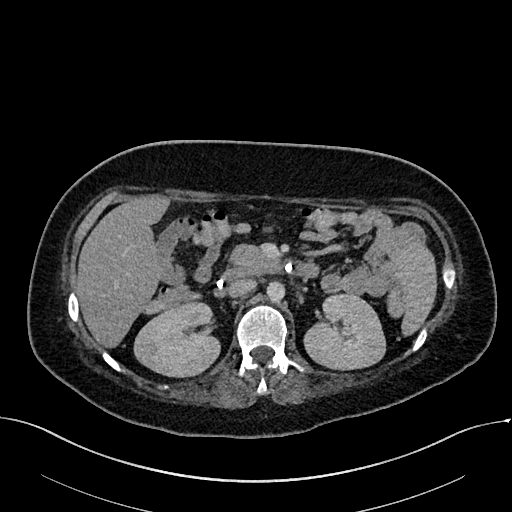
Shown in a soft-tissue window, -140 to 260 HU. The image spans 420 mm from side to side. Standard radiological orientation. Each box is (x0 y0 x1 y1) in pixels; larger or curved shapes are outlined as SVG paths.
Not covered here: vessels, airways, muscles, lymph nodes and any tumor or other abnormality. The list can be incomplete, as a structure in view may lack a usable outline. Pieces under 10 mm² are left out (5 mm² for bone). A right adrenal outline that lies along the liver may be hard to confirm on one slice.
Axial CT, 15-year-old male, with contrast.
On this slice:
| Organ or tissue | Where |
|---|---|
| Liver | outline M154 197L169 200L162 216L149 226L154 241L157 285L121 340L113 347H105L92 334L80 307V253L91 231L109 212L127 202Z |
| Right kidney | outline M193 301L203 302L211 309V320L195 326L192 332L219 341L221 348L215 361L200 373L189 377L163 375L140 363L134 354L133 345L143 326L163 312Z |
| Large bowel | outline M181 284L187 285L190 290L201 293L204 298L183 301L156 313H142L144 307L156 298L160 286L176 287Z; (193 229 201 244); outline M213 210H223L227 215L226 219L224 221L212 225H202L200 222L202 216Z; (266 212 272 216); outline M303 207H321L327 208L331 211L340 212L355 211L357 212L358 217L354 225H350L343 221H340L330 227H325L313 223L302 216L300 214V211Z; outline M377 213L384 214L391 219L392 226L389 229L379 227L375 224L373 218Z; outline M396 285L400 287L403 293L404 310L399 317L393 318L387 312V299L388 294Z |
| Small bowel | outline M183 216L191 217L195 221L196 226L188 239H180L177 242L169 256V261L171 263L175 262L181 265L186 270L187 275L182 283L168 284L160 280L156 243L166 227L176 218Z; outline M239 222L248 223L251 228L250 232H235L221 241L219 243L220 254L211 265L210 279L206 283H199L193 277L192 272L193 268L200 262L207 249L203 244V236L201 231L205 228H209L221 223L232 224Z; (262 225 275 233); outline M306 222L321 228H334L337 235L332 240L327 242L316 240H301L299 238L300 233L309 229L308 227H304V224Z; outline M304 263H314L318 265L319 271L317 275L314 277L300 276L299 274L302 271Z; outline M405 221L419 224L424 230L426 238L423 241H409L402 248L395 261L397 278L395 286L382 296L370 295L366 292L357 295L343 290L327 293L322 289L320 281L327 274L333 273L341 277L358 265L369 269L370 265L365 260V256L376 240L379 227L395 226Z; outline M368 208H374L377 210L373 213L370 220L372 225L371 229L360 235H354V229L359 221L360 215Z |
| Duodenum | outline M226 277H234L235 279L223 297H216L213 291V284L218 278Z; outline M288 258H295L302 263L299 272L296 274H287L281 270L280 264Z |
| Pancreas | outline M244 243L256 246L265 256L279 259L280 261L278 263V267L280 273L261 276L223 275L225 269L228 266L232 250L237 245Z |
| Vertebral canal | outline M259 346H267L274 351L273 355L268 361L259 362L251 354V350Z |
| Left kidney | outline M341 293L358 297L368 303L383 329L385 353L377 362L367 367L351 370L325 367L314 361L305 349V332L324 320L323 300Z |
| Spleen | outline M412 242L424 244L431 252L436 270V290L433 303L425 320L416 331L405 337L402 334L401 326L405 314L406 297L397 274V261L403 250Z |
| Bone | outline M72 294L77 300L78 304L77 318L75 320L71 317L68 311V302Z; (103 353 119 370); outline M258 306H267L281 315L286 329L283 352L290 361L300 368L289 363L285 373H283L278 365L275 367L269 366L273 363L272 358L275 355V351L269 345L259 344L249 351L252 359L251 362L256 364V367H245L240 374L243 355L239 344L238 326L242 318Z; (258 379 266 392); (414 330 425 349); (444 271 453 287) |
| Body surface (skin) | outline M165 140H248L346 146L388 154L427 170L444 182L467 207L491 263L497 315L486 349L476 361L456 375L400 403L279 437H182L123 421L87 401L57 379L38 360L30 344L26 307L38 245L54 207L81 176L115 154Z |